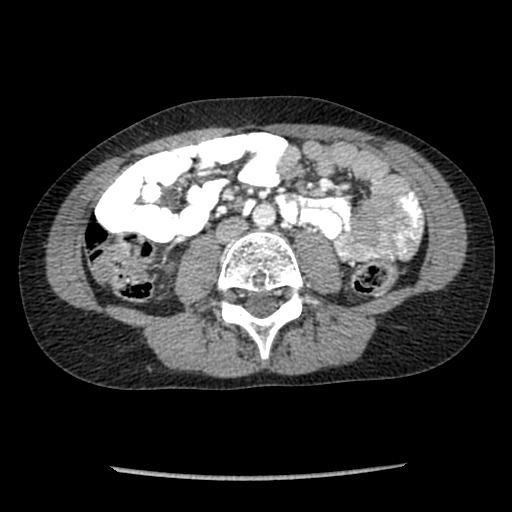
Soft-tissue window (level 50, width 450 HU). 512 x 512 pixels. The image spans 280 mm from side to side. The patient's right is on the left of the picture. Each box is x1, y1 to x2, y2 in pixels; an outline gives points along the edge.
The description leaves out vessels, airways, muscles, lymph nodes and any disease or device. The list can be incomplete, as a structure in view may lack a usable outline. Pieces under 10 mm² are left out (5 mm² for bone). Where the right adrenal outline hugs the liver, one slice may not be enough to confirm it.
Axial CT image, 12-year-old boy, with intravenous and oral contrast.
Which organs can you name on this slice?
Small bowel, large bowel and right kidney.
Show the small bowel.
Outline [248, 133, 278, 136, 294, 147, 309, 140, 322, 146, 346, 142, 383, 159, 390, 173, 398, 174, 406, 181, 423, 211, 423, 233, 413, 256, 405, 261, 372, 257, 346, 262, 339, 257, 331, 240, 315, 226, 307, 222, 295, 224, 287, 221, 275, 201, 275, 196, 281, 193, 342, 197, 354, 207, 370, 197, 372, 182, 369, 179, 359, 179, 349, 167, 344, 166, 337, 166, 334, 173, 323, 177, 316, 173, 316, 163, 306, 158, 300, 160, 305, 169, 303, 175, 282, 179, 276, 187, 255, 185, 236, 177, 249, 161, 249, 151, 241, 158, 222, 165, 202, 169, 191, 167, 171, 185, 162, 184, 161, 195, 153, 203, 166, 206, 177, 214, 188, 204, 185, 196, 192, 184, 199, 186, 217, 178, 229, 180, 221, 188, 205, 224, 194, 235, 178, 233, 169, 241, 160, 242, 139, 231, 106, 227, 96, 216, 94, 207, 102, 194, 139, 160, 206, 140]; x1=241 y1=198 x2=256 y2=215.
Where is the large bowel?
Outline [90, 214, 108, 230, 135, 232, 155, 243, 155, 255, 147, 266, 153, 283, 153, 291, 147, 300, 119, 297, 109, 284, 101, 285, 95, 279, 88, 265, 82, 241, 83, 227]; x1=351 y1=260 x2=396 y2=296.
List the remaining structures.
Right kidney: x1=164 y1=262 x2=174 y2=273
Bone: outline [258, 231, 274, 233, 285, 241, 294, 255, 302, 279, 302, 284, 296, 290, 301, 300, 301, 312, 276, 331, 268, 356, 264, 359, 256, 341, 244, 327, 223, 319, 222, 303, 238, 305, 252, 316, 262, 319, 290, 300, 294, 289, 290, 285, 281, 285, 273, 291, 260, 292, 233, 286, 224, 290, 218, 286, 222, 266, 233, 242]
Body surface (skin): outline [274, 95, 320, 98, 387, 122, 436, 148, 468, 177, 487, 210, 495, 252, 491, 295, 474, 336, 453, 357, 420, 373, 319, 385, 229, 390, 116, 389, 89, 383, 60, 368, 43, 352, 32, 335, 22, 305, 18, 277, 24, 230, 48, 188, 93, 147, 156, 112, 195, 100]